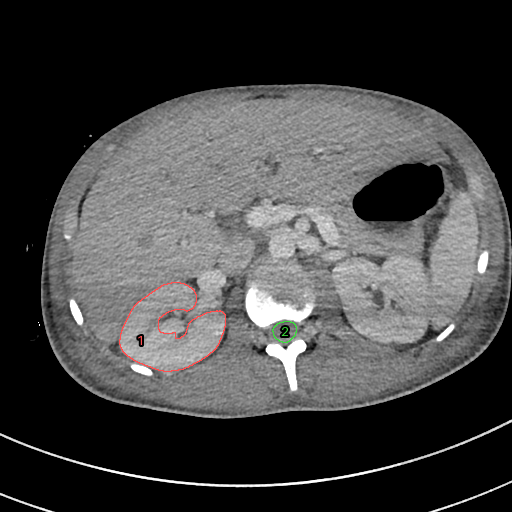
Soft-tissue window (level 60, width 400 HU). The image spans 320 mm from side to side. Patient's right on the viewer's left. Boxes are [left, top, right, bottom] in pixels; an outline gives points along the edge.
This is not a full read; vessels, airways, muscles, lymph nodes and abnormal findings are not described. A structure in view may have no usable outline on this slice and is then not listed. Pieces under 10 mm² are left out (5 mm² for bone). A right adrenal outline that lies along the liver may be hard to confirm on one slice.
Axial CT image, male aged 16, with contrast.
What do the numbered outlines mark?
1: right kidney
2: vertebral canal
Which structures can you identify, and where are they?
| Organ or tissue | Where |
|---|---|
| Liver | outline 258,99 330,102 388,112 428,133 440,145 447,161 419,157 394,161 375,172 342,202 306,205 259,195 239,212 216,214 213,221 226,234 216,264 196,275 164,282 147,292 129,309 116,339 109,344 102,343 84,316 72,277 82,211 92,187 109,164 148,130 193,112 |
| Right kidney | outline 171,282 191,287 196,294 196,302 187,311 175,309 160,317 158,328 161,332 175,332 175,337 179,338 192,319 216,310 225,314 225,326 218,345 207,356 183,369 163,371 127,356 120,347 119,339 133,306 161,285 |
| Vertebral canal | outline 283,321 293,322 296,326 295,335 287,342 282,342 276,339 272,331 273,327 277,323 |
| Pancreas | outline 333,204 345,207 357,221 377,232 394,232 419,226 423,236 423,254 416,256 411,254 356,254 351,252 344,244 330,210 |
| Left kidney | outline 390,256 416,259 426,274 427,327 420,337 406,343 375,341 358,332 347,319 332,276 334,267 342,260 362,258 382,266 |
| Stomach | outline 410,159 437,162 446,169 450,181 450,195 446,203 430,218 406,228 380,231 357,219 349,209 350,196 384,168 |
| Spleen | outline 463,191 468,194 477,217 475,263 463,303 452,319 444,327 437,329 430,319 429,268 432,247 449,211 450,202 |
| Bone | [70, 300, 82, 323]; [131, 364, 151, 375]; outline 252,286 254,286 260,292 264,293 267,297 271,297 272,300 278,304 288,304 297,311 302,310 306,304 311,304 311,310 300,321 295,321 292,319 280,319 264,327 259,326 250,318 246,309 246,295; outline 298,339 303,340 306,346 305,349 300,352 295,359 295,377 297,387 293,390 290,387 286,371 281,360 268,354 266,351 266,347 268,344 276,343 284,349 286,349 292,342; [437, 325, 453, 340]; [478, 252, 487, 272] |
| Body surface (skin) | outline 303,83 378,90 419,102 449,118 477,146 494,173 510,210 510,308 494,338 462,368 419,391 384,403 341,411 285,411 218,419 125,405 86,389 55,357 43,325 40,302 48,223 56,197 73,166 103,134 166,100 225,86 |